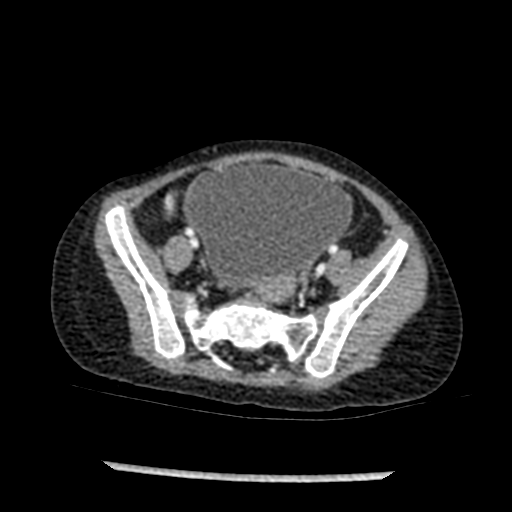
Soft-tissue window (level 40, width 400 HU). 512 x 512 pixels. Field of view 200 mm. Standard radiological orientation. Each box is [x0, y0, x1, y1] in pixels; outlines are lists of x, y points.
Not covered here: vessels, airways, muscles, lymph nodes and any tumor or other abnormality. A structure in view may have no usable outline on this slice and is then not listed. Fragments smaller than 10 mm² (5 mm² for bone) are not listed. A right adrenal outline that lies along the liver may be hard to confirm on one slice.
CT, axial slice, girl, 2 years old, with intravenous and oral contrast.
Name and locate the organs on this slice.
[{"structure": "small intestine", "location": ["[165, 190, 174, 215]"]},
{"structure": "urinary bladder", "location": ["outline 256,164 303,170 333,182 348,197 351,215 346,227 306,265 243,283 227,283 220,280 208,264 202,242 188,218 185,197 192,181 202,172"]},
{"structure": "large intestine", "location": ["[251, 272, 301, 303]"]},
{"structure": "bones", "location": ["outline 118,206 123,209 125,223 139,257 166,293 184,346 182,353 174,357 168,358 156,349 151,319 143,292 111,240 105,220 106,214", "outline 234,304 264,308 290,318 302,319 312,315 317,322 317,331 307,342 304,352 291,361 282,344 270,339 258,347 240,347 229,338 220,338 213,341 208,353 199,349 188,330 186,312 199,310 210,315", "[212, 356, 230, 370]", "outline 398,239 405,242 407,248 392,278 356,318 335,360 333,370 323,377 312,375 306,369 306,359 317,345 324,329 325,318 330,311 330,305 353,291"]},
{"structure": "skin surface", "location": ["outline 246,138 291,140 336,152 380,180 425,225 453,281 463,327 455,364 432,393 405,405 296,413 122,387 93,375 68,354 54,327 50,282 58,243 76,211 99,188 113,180 203,146"]}]